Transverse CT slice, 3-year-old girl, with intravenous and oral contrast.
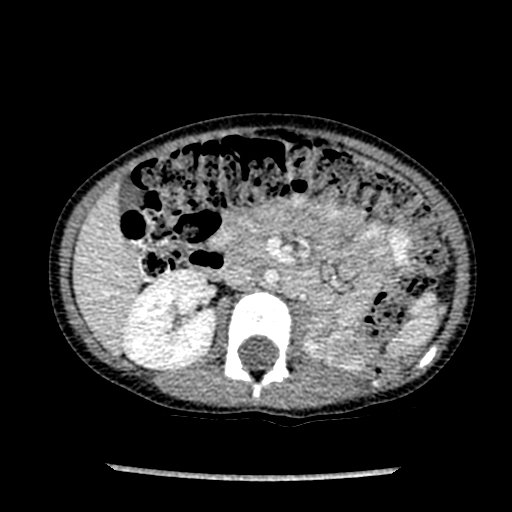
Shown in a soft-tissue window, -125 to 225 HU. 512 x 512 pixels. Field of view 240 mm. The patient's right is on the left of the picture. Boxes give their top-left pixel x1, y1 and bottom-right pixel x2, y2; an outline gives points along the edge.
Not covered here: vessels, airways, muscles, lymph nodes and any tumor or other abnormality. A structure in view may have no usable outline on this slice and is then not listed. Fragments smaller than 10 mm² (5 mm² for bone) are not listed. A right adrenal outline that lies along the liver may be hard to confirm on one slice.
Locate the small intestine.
Outline [321, 196, 329, 196, 342, 205, 356, 206, 367, 220, 378, 220, 401, 228, 409, 237, 409, 259, 375, 287, 357, 316, 355, 328, 367, 347, 368, 355, 355, 371, 334, 369, 302, 354, 301, 339, 310, 318, 309, 299, 303, 293, 291, 299, 285, 296, 281, 289, 282, 274, 272, 260, 284, 266, 296, 264, 300, 252, 295, 242, 278, 235, 249, 231, 236, 234, 224, 246, 208, 244, 234, 213, 265, 210, 277, 204]; outline [434, 292, 437, 294, 438, 299, 445, 305, 445, 310, 442, 315, 440, 315, 436, 311, 424, 311, 417, 312, 411, 315, 410, 314, 412, 306, 422, 301].
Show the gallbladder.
At x1=118 y1=179 x2=141 y2=209.
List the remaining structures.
Liver: outline [116, 182, 119, 182, 117, 228, 123, 241, 135, 253, 139, 285, 123, 315, 120, 350, 113, 352, 98, 340, 80, 311, 74, 292, 72, 264, 76, 241, 86, 217, 96, 201]
Large intestine: outline [229, 132, 249, 135, 313, 134, 390, 168, 418, 187, 434, 206, 451, 259, 430, 291, 409, 307, 405, 321, 387, 343, 384, 360, 390, 367, 390, 374, 384, 381, 369, 384, 362, 378, 362, 370, 370, 359, 372, 348, 360, 333, 359, 320, 377, 289, 410, 262, 412, 239, 406, 228, 382, 218, 370, 217, 353, 202, 342, 202, 329, 193, 305, 194, 261, 208, 230, 212, 207, 241, 186, 248, 174, 268, 150, 280, 143, 277, 137, 247, 125, 237, 120, 226, 120, 212, 134, 210, 143, 203, 142, 193, 130, 180, 132, 167, 149, 156, 180, 144]
Right kidney: outline [180, 270, 196, 272, 207, 281, 209, 302, 195, 307, 193, 314, 209, 306, 214, 310, 215, 324, 209, 349, 198, 360, 180, 368, 151, 369, 138, 365, 127, 357, 123, 349, 128, 309, 151, 284]
Duodenum: x1=184 y1=248 x2=232 y2=276
Pancreas: x1=229 y1=235 x2=268 y2=269
Spinal canal: x1=238 y1=334 x2=278 y2=368
Spleen: x1=388 y1=315 x2=437 y2=357
Bones: outline [257, 291, 276, 297, 285, 305, 290, 317, 288, 343, 283, 352, 284, 366, 288, 375, 281, 381, 271, 381, 266, 384, 263, 383, 264, 377, 273, 369, 280, 357, 280, 349, 265, 335, 250, 335, 237, 348, 241, 368, 247, 373, 248, 379, 233, 379, 225, 373, 229, 326, 233, 311, 238, 303]; x1=420 y1=348 x2=435 y2=366
Skin surface: outline [249, 113, 318, 116, 369, 132, 428, 169, 461, 208, 471, 232, 476, 260, 471, 317, 448, 361, 430, 380, 411, 393, 355, 411, 304, 418, 181, 411, 155, 404, 105, 379, 90, 368, 66, 340, 51, 302, 48, 261, 56, 222, 71, 195, 105, 164, 160, 134, 204, 120]